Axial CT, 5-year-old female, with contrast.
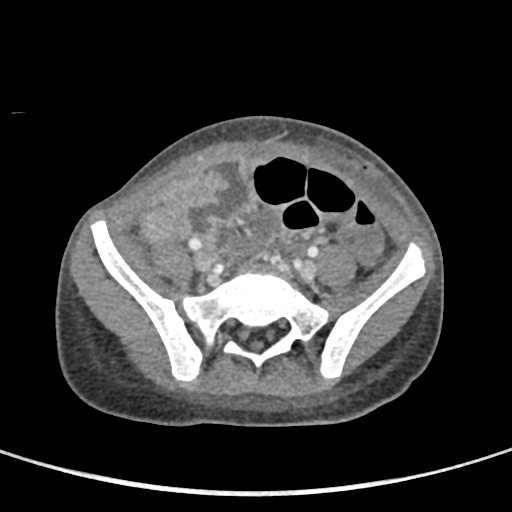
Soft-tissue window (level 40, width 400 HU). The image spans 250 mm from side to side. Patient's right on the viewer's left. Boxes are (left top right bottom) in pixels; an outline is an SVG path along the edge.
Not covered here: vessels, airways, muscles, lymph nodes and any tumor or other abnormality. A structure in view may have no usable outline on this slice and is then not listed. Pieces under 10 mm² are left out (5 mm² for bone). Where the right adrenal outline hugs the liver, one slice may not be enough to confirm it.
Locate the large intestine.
Outline M278 155L333 173L361 197L384 233L383 255L376 265L363 266L338 239L339 224L324 217L305 196L270 206L279 214L281 228L267 239L260 251L246 257H235L227 251L225 240L228 236L250 237L253 234L250 218L259 206L251 177L253 169Z.
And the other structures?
Small intestine: outline M239 155L261 159L250 172L257 204L255 209L240 214L213 238L181 234L172 240L155 241L143 234L139 216L156 188L196 166Z; (274 198 321 232)
Skeleton: outline M102 220L105 222L114 247L130 269L158 295L173 302L175 311L201 354L198 373L194 378L182 380L172 373L166 347L152 320L140 303L104 265L91 228L93 224Z; outline M248 273L271 275L283 280L311 304L327 313L326 321L308 339H294L288 350L264 359L259 365L250 357L225 351L226 344L231 341L243 352L259 356L291 331L292 325L285 316L263 325H250L229 316L218 325L212 341L208 342L183 305L186 297L206 296Z; outline M411 243L421 253L424 262L423 274L389 297L370 315L355 337L345 357L340 374L335 377H325L320 370L322 354L336 322L342 315L366 300L388 279L403 259Z
Outer skin contour: outline M253 115L295 118L338 130L382 158L416 196L433 225L443 262V316L431 359L398 397L361 417L334 424L161 426L123 419L90 406L66 382L55 340L57 281L72 231L91 207L176 140L216 122Z